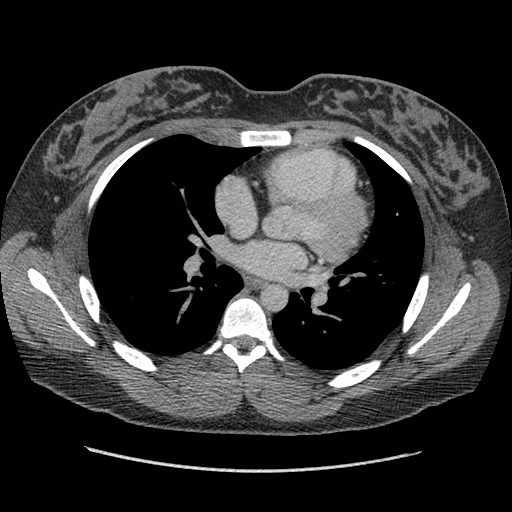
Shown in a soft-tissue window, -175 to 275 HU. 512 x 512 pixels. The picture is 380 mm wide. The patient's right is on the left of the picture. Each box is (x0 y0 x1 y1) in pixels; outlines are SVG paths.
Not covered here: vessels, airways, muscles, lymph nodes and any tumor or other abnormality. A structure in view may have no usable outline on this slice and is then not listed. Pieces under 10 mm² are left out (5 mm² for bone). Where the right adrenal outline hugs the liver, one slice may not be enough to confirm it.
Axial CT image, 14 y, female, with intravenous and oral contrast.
On this slice:
The spinal canal is at (235 335 253 350). Right lung: outline M178 134L192 136L213 146L253 148L255 151L226 173L213 188V209L223 227L221 233L208 234L202 228L188 206L186 187L177 188L182 207L194 228L185 238L195 248L181 266L186 284L167 289L168 292L187 294L177 310L175 322H180L194 293L203 289L191 283L195 276H204L201 271L203 250L213 257L216 268L228 266L236 272L242 285L225 304L213 334L204 343L180 353L163 355L131 343L104 308L92 278L88 239L96 207L113 176L142 149Z. Left lung: outline M349 142L372 152L406 183L421 219L423 255L411 298L397 324L366 357L344 367L319 369L298 359L282 346L274 332V317L287 306L294 293L304 303L301 291L309 288L312 290L309 296L311 312L341 322V317L321 308L328 300L330 280L340 276L337 286L341 288L353 278L368 275L364 271L336 272L364 246L376 217L372 180L364 164L347 147Z. The heart is at outline M306 144L336 146L359 160L369 174L374 212L367 239L358 253L315 284L290 286L250 273L217 253L213 238L224 231L214 207L213 191L226 175L258 154Z. Esophagus at outline M242 272L264 280L266 283L262 287L251 288L246 283L242 275Z. Right breast at outline M178 66H203L229 76L240 89L235 112L230 115L177 117L142 125L104 154L77 187L63 197L38 195L24 185L21 178L24 160L38 138L57 119L112 82Z. Left breast: outline M329 76L373 80L403 88L460 122L495 168V186L487 202L470 216L451 220L422 174L381 136L352 121L301 113L296 107L301 89L311 81Z. Bones: outline M31 268L40 273L45 278L49 288L71 319L94 342L92 345L89 344L71 327L54 300L49 295L32 285L28 277V270Z; outline M82 277L89 282L97 297L99 303L97 321L94 320L90 315L82 298L79 287V281Z; outline M149 139H151L150 141L140 147L128 157L113 173L90 206L89 201L92 192L104 170L126 150L140 142Z; outline M116 342L129 348H132L143 354L149 359L154 369L145 370L132 365L116 351L114 347V344Z; (205 341 220 353); outline M242 298H248L254 301L262 310L265 317L266 328L269 332L268 337L271 339V343L282 358L281 359H278L268 349L264 340L257 337L246 333L231 337H225L222 335L221 328L224 324V317L227 309L232 303Z; outline M226 344H231L236 349L237 354L242 356L249 355L251 351L256 346L259 345H262L265 348V353L261 357L257 358L248 364L240 371L238 369L237 364L224 352L223 348Z; (241 131 290 145); outline M373 361L379 363L377 368L367 377L357 383L340 387H335L330 384V382L344 372L358 366L368 364Z; outline M356 137H360L371 142L389 154L404 169L409 179L400 174L371 149L355 141Z; outline M425 276L427 277V291L425 299L412 324L407 330L404 331V317L420 279Z; outline M467 283L470 285V289L467 297L459 310L437 329L413 353H409L408 351L410 348L419 342L441 319L459 291Z. The skin surface is at outline M164 66L217 68L253 90H285L317 74L376 78L430 98L475 133L493 162L510 217L511 272L510 293L497 338L479 379L468 393L404 421L375 429L327 435H236L135 425L79 407L35 381L18 349L1 294V218L12 183L37 138L70 105L108 82Z.